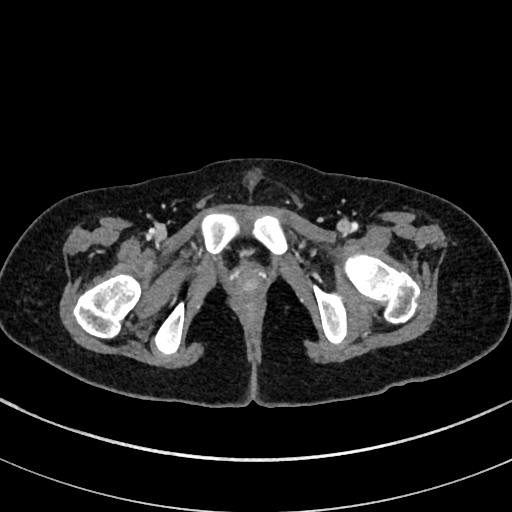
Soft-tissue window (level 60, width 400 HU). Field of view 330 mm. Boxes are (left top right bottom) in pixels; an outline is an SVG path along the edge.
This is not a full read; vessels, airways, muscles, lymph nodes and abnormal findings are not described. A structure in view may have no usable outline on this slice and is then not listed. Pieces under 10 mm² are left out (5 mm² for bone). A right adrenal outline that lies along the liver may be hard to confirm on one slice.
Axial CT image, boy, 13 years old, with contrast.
On this slice:
[{"structure": "prostate", "location": ["(237 271 259 293)"]},
{"structure": "right proximal femur", "location": ["outline M116 276L133 278L139 285V296L134 305L119 321L118 331L111 337H100L88 332L79 323L74 310L78 300L87 291Z"]},
{"structure": "left proximal femur", "location": ["outline M359 255L371 256L379 260L394 270L404 273L417 285L419 294L415 300V309L408 319L402 322L388 321L384 316L388 302L366 295L353 284L346 273V262L350 257Z"]},
{"structure": "other bones", "location": ["(155 303 184 354)", "(202 214 238 253)", "(253 216 287 254)", "(313 286 346 343)"]},
{"structure": "skin surface", "location": ["outline M234 158H276L327 172L388 180L453 203L484 230L510 266V330L484 357L445 377L401 385L362 399L304 407L257 404L199 407L126 397L88 385L59 371L1 333V262L44 211L79 192L133 184Z"]}]